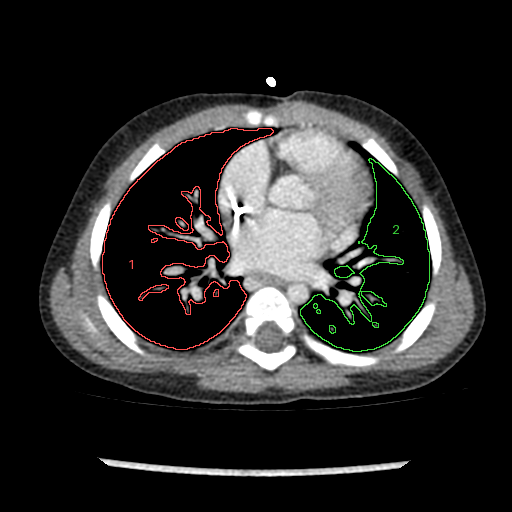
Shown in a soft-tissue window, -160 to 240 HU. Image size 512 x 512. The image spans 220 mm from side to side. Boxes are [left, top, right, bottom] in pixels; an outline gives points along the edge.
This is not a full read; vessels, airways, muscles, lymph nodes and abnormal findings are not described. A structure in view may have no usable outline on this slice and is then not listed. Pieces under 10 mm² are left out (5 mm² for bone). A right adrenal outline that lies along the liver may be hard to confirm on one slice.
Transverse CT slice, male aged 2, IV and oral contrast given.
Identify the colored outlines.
1: right lung
2: left lung
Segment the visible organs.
| Structure | Location |
|---|---|
| Right lung | outline 230,128 271,128 273,132 241,146 221,169 215,203 222,234 207,224 210,218 199,209 200,190 197,186 191,193 181,192 192,206 192,232 180,233 163,225 149,225 148,228 163,237 192,242 198,249 205,244 222,241 227,246 229,256 224,262 210,255 203,266 173,263 161,270 162,276 184,279 177,292 187,314 190,313 188,301 203,302 204,291 213,281 226,288 230,280 237,280 246,297 229,323 207,341 187,349 160,345 135,331 110,298 102,273 108,225 129,188 157,160 181,142 with a hole 162,284 168,287 160,292 148,292 141,300 138,298 151,287 |
| Heart | outline 299,129 333,137 361,156 371,179 369,205 349,244 323,261 314,277 296,281 268,269 242,273 230,257 219,213 219,191 225,169 230,160 245,148 |
| Esophagus | [253, 273, 286, 285] |
| Spinal canal | outline 264,322 276,323 282,332 281,343 276,351 263,351 259,349 254,343 255,332 258,327 |
| Left lung | outline 369,158 396,179 421,218 429,251 429,282 418,311 395,337 374,349 352,351 336,347 314,333 300,315 300,309 314,295 321,294 334,301 350,323 354,322 350,310 353,304 370,321 371,316 358,296 364,281 359,273 378,262 403,262 398,257 378,255 373,252 375,245 368,248 361,242 376,207 376,182 with a hole 362,291 372,292 386,305 372,305 361,294; [334, 265, 354, 277] |
| Bones | outline 107,204 109,205 109,216 101,244 101,250 95,265 92,261 90,253 91,235 94,224 100,211; outline 99,296 105,299 131,331 134,337 134,343 141,352 130,348 112,331 104,319 98,305; outline 155,144 157,144 164,151 139,174 131,179 130,177 134,169; outline 246,344 249,344 266,354 281,352 288,346 292,346 295,350 294,353 287,360 273,369 268,369 262,367 239,351 239,348; outline 266,287 276,289 287,300 291,310 290,317 293,322 293,327 288,332 285,332 274,320 264,320 252,334 248,334 246,329 246,320 251,316 246,312 247,304 256,292; [247, 112, 260, 123]; [264, 116, 273, 124]; outline 306,337 314,342 338,352 361,357 369,357 373,358 375,361 368,365 361,366 349,365 344,363 333,363 322,354 313,349 307,342; outline 370,139 372,139 392,161 396,169 395,173 386,167 364,147 363,145; outline 430,304 433,304 434,309 428,324 420,335 409,346 404,349 398,350 399,346 402,343 404,333 410,324 419,313; outline 425,207 429,210 433,217 440,239 441,259 436,272 433,265 428,234 424,221 423,211 |
| Skin surface | outline 258,91 320,91 365,101 405,126 434,162 469,241 484,294 483,322 476,339 466,353 434,381 403,393 360,399 275,405 205,404 147,395 98,378 71,362 50,339 39,308 42,270 77,186 104,143 133,117 162,102 197,93 |